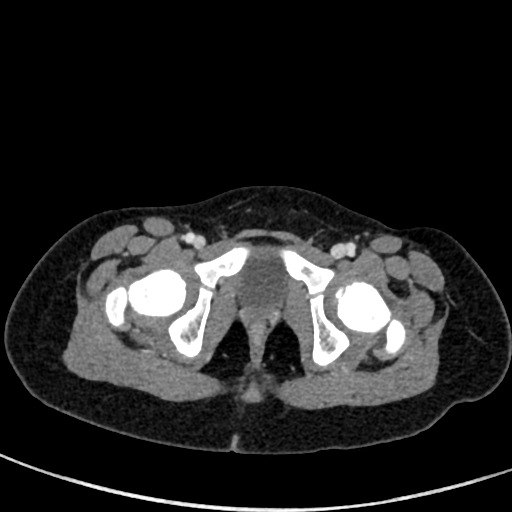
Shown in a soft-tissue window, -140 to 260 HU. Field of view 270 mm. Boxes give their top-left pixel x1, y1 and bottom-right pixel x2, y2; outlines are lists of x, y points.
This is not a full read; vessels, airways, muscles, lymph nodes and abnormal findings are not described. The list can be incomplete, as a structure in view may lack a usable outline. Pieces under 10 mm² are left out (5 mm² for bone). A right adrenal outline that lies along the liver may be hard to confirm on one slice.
CT, axial slice, 4 y, female, with contrast.
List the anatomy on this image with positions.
- Right proximal femur: outline [162, 269, 176, 270, 184, 277, 188, 291, 182, 307, 168, 316, 150, 316, 138, 313, 128, 305, 124, 311, 123, 324, 120, 326, 110, 324, 105, 313, 107, 295, 120, 285, 128, 285]
- Urinary bladder: x1=239 y1=251 x2=285 y2=307
- Rectum: x1=249 y1=320 x2=267 y2=347
- Left proximal femur: outline [355, 281, 371, 284, 378, 291, 392, 315, 402, 323, 406, 338, 399, 352, 390, 354, 386, 351, 387, 334, 384, 330, 376, 332, 355, 331, 347, 327, 338, 317, 334, 293, 340, 286]
- Other bones: outline [201, 287, 212, 293, 209, 299, 210, 307, 204, 326, 201, 348, 197, 354, 190, 357, 181, 353, 176, 348, 170, 337, 168, 329, 175, 320, 195, 306]; outline [240, 247, 246, 249, 247, 254, 239, 270, 229, 276, 220, 276, 213, 287, 205, 285, 202, 282, 200, 276, 196, 272, 194, 268, 195, 266, 197, 264, 211, 261, 234, 248]; outline [285, 250, 295, 252, 312, 264, 333, 272, 332, 278, 322, 291, 311, 294, 309, 292, 308, 286, 303, 280, 298, 280, 290, 275, 283, 257, 283, 252]; outline [319, 294, 323, 296, 323, 311, 325, 317, 348, 339, 347, 347, 334, 360, 325, 365, 316, 363, 312, 356, 314, 345, 314, 327, 310, 300]
- Skin surface: outline [265, 185, 310, 190, 391, 226, 431, 227, 453, 237, 482, 268, 510, 313, 510, 372, 489, 394, 454, 408, 415, 437, 370, 449, 325, 451, 298, 457, 196, 453, 142, 443, 63, 417, 28, 392, 1, 346, 1, 327, 29, 272, 64, 233, 82, 220, 110, 209, 186, 204, 235, 188]